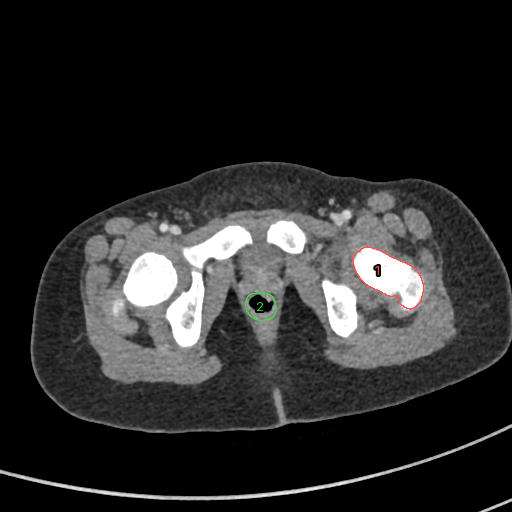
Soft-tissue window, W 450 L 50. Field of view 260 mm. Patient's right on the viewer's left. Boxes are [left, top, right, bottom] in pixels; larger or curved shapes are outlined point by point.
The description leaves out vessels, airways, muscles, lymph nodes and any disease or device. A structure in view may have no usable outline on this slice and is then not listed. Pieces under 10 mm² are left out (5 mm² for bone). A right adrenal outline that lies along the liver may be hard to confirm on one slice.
Axial CT, 4 y, female, with contrast.
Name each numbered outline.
1: upper left femur
2: rectum
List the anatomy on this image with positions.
The upper right femur is at [113, 298, 124, 315]; outline 145,252 154,252 166,256 173,264 177,275 177,283 171,296 166,301 154,306 139,306 131,303 124,295 122,289 132,264. Bladder: outline 257,242 271,244 280,251 282,255 282,265 277,273 272,275 252,276 248,275 241,269 239,264 240,251 244,247. Rectum: outline 256,292 267,293 273,297 276,305 276,311 272,317 264,320 258,320 251,317 246,311 245,300 247,296 251,293. The upper left femur is at outline 366,246 379,249 413,266 417,270 423,283 423,292 420,302 415,307 410,309 404,307 399,303 396,296 386,295 368,286 359,278 354,269 352,259 357,251. The remaining bones are at outline 193,271 199,272 201,275 204,289 200,333 195,343 190,346 181,346 173,335 172,327 166,317 166,312 170,305 183,292 187,292 190,289; outline 236,225 242,227 249,233 251,242 244,244 230,256 224,259 208,257 200,268 193,265 185,257 183,253 184,248 196,246 224,228; outline 281,220 293,222 303,233 305,241 303,248 300,252 290,253 275,243 269,242 267,240 267,233 270,226; outline 325,280 336,285 346,286 355,296 357,325 346,337 336,333 330,325 327,313 327,304 322,287 322,283. Body surface (skin): outline 248,162 286,162 369,180 422,179 451,191 474,214 510,270 510,351 468,379 400,405 270,430 143,433 85,421 66,412 40,385 30,352 36,293 44,267 56,246 80,223 124,200 215,168.